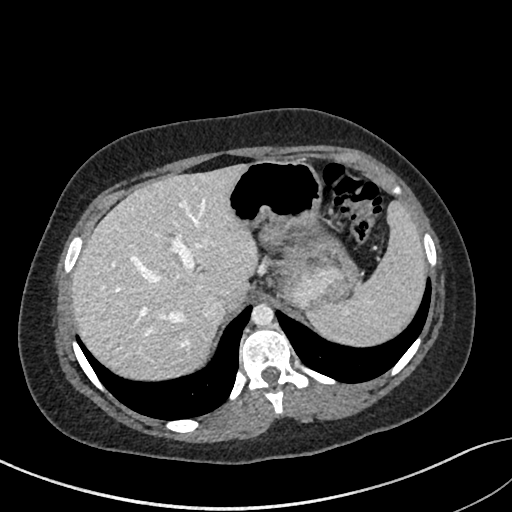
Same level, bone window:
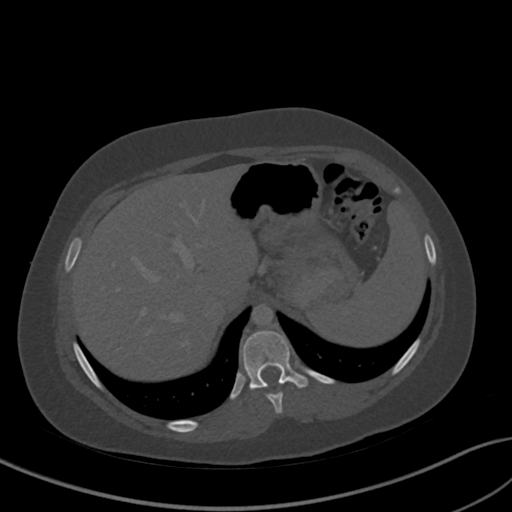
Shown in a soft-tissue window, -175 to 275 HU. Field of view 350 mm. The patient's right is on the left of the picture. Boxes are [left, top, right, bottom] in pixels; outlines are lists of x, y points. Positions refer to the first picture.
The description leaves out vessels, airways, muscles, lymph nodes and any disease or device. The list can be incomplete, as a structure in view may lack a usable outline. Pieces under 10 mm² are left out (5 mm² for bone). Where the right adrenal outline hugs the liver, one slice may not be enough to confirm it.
Pediatric CT, axial slice, 10-year-old girl, contrast given.
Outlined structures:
Vertebral canal: outline 267,366 275,366 280,369 278,378 274,383 269,383 262,378 262,371
Right lung: outline 248,308 249,318 241,330 237,346 237,370 231,390 216,407 200,415 161,419 135,411 100,380 85,355 85,350 104,368 129,382 153,384 177,380 203,370 212,361 224,331
Left lung: outline 426,291 429,294 429,306 417,336 388,369 364,381 351,383 341,381 309,367 296,352 278,320 278,314 281,313 332,344 348,348 375,348 393,340 411,324
Liver: outline 241,164 245,166 232,183 226,203 232,216 252,238 257,251 257,264 247,278 249,286 246,293 222,319 204,360 197,367 156,380 120,375 88,348 74,320 72,281 86,242 102,219 137,190 167,178
Spleen: outline 394,200 401,201 407,209 421,242 425,284 417,308 407,325 385,341 363,346 331,341 314,327 305,312 349,300 373,275 389,248 391,227 387,212
Stomach: outline 262,160 306,162 316,172 322,189 319,222 339,240 362,275 361,282 349,297 314,306 295,306 278,295 276,262 282,245 292,235 291,230 268,219 246,225 229,205 230,192 245,168
Small bowel: outline 265,222 277,224 285,228 289,232 289,235 280,243 277,249 277,253 274,255 268,253 263,248 257,236 260,227
Large bowel: outline 331,161 341,162 351,173 371,180 381,190 383,199 381,217 367,240 362,244 350,233 348,220 340,216 333,207 330,194 321,178 322,168
Bone: outline 75,238 79,238 81,240 81,247 71,269 69,271 66,271 64,263 65,258 70,244; outline 74,342 79,347 102,388 96,386 83,370 74,352; outline 177,420 192,420 197,423 197,426 189,432 178,432 170,429 167,426 169,422; outline 238,372 244,376 245,380 239,393 232,399 230,395 236,382; outline 261,330 270,330 284,336 289,346 288,362 295,372 307,379 307,384 304,387 299,388 290,381 282,384 278,383 281,371 274,365 268,365 260,374 267,386 250,389 250,378 244,369 241,349 252,334; outline 280,391 283,394 281,402 282,411 280,413 277,413 274,409 273,404 266,397 266,394 274,394; outline 302,368 306,368 326,376 332,379 334,382 331,384 322,383 305,372; outline 418,339 419,344 414,354 398,372 392,374 393,368 414,342; outline 426,234 431,238 435,248 436,258 434,264 432,264 428,260 425,252 424,237
Body surface (skin): outline 275,108 318,110 365,128 409,161 436,191 463,240 475,289 473,337 459,377 439,401 417,417 351,443 300,457 216,465 108,451 67,436 46,418 34,401 18,347 20,305 28,272 64,188 93,154 127,134 173,122